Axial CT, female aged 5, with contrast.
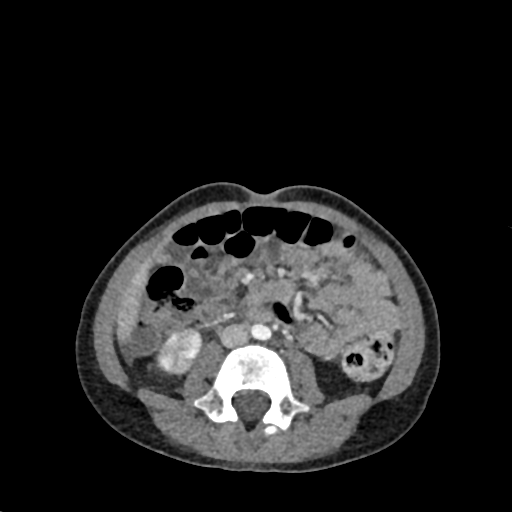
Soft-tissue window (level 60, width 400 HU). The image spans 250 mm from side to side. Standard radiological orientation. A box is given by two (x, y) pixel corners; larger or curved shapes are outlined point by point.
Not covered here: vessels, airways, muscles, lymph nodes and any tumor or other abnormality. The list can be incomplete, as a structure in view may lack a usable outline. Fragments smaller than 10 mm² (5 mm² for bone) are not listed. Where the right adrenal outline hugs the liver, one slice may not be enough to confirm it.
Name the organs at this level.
Liver, large intestine, small intestine and right kidney.
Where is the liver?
Outline (166, 237) (168, 237) (165, 243) (149, 265) (143, 279) (132, 331) (127, 341) (122, 346) (120, 346) (117, 340) (117, 324) (120, 309) (128, 287) (143, 262).
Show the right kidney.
At (158, 329)-(200, 373).
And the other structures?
- Large intestine: outline (166, 263) (175, 263) (183, 268) (186, 282) (184, 290) (195, 298) (197, 314) (188, 324) (171, 331) (153, 351) (144, 355) (133, 355) (128, 350) (128, 343) (136, 325) (144, 286) (151, 273); (340, 232)-(357, 250); (342, 332)-(395, 381); (359, 252)-(369, 264)
- Small intestine: outline (256, 204) (306, 210) (332, 221) (343, 252) (356, 250) (360, 264) (372, 265) (387, 275) (391, 301) (399, 313) (397, 329) (394, 332) (378, 330) (365, 334) (335, 356) (327, 358) (304, 350) (276, 321) (255, 321) (235, 311) (199, 320) (199, 302) (186, 289) (184, 266) (177, 261) (159, 263) (156, 259) (172, 233) (189, 222) (221, 210)
- Skeleton: outline (245, 346) (260, 346) (274, 352) (285, 367) (292, 397) (307, 408) (297, 410) (284, 429) (277, 426) (272, 433) (266, 432) (266, 428) (271, 425) (263, 419) (272, 401) (269, 394) (261, 389) (239, 389) (232, 395) (231, 405) (237, 416) (234, 421) (214, 421) (203, 409) (194, 405) (195, 400) (204, 397) (214, 388) (218, 373) (228, 355) (233, 350)
- Outer skin contour: outline (217, 182) (236, 184) (260, 193) (291, 186) (316, 186) (333, 191) (379, 222) (411, 256) (435, 304) (440, 358) (437, 377) (421, 415) (394, 443) (361, 459) (315, 471) (232, 471) (187, 463) (147, 449) (113, 429) (93, 408) (80, 384) (75, 362) (78, 322) (90, 288) (117, 250) (150, 218) (182, 194)